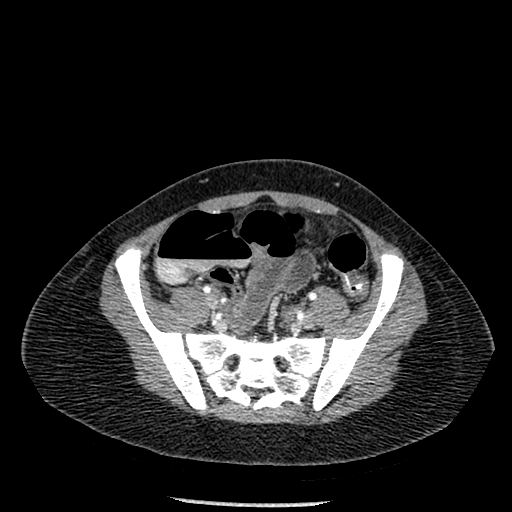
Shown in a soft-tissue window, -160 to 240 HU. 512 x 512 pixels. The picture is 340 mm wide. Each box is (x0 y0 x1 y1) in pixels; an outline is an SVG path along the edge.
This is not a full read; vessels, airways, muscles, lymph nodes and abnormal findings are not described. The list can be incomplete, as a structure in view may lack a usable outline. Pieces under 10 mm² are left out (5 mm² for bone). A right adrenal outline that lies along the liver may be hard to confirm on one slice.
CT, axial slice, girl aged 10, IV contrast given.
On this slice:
Large intestine: outline M193 208L232 212L235 216V233L251 247V259L243 268L216 266L180 285L163 283L154 270V252L158 239L172 220Z; (325 231 369 301)
Small intestine: outline M256 208L288 210L302 216L307 224L298 235V241L305 248L316 251L317 256L312 277L301 289L291 295L284 291L276 293L260 320L248 331L238 334L229 327L225 318L231 290L212 281L207 274L217 268H225L242 288L245 286L254 249L240 235L239 226L244 215Z
Gonad (ovary): (284 306 295 323)
Bones: outline M129 249L140 252L139 287L150 321L161 332L181 334L186 354L189 353L186 342L189 333H222L245 343L255 339V343L263 344L279 342L295 334L297 338H324L320 367L306 378L309 385L298 402L285 400L276 407L254 409L258 400L275 390L271 386L246 384L240 386L249 396L246 406L227 396H218L207 381L209 375L201 363L188 355L186 357L195 370L205 401L202 409L193 407L170 375L125 292L116 260Z with a hole M232 353L240 356V364L225 371L221 366Z with a hole M276 355L285 357L298 373L281 374L273 364L272 359Z; outline M384 254L394 255L402 261L400 282L395 298L379 325L368 338L339 390L317 410L313 404L314 393L323 367L328 361L334 338L352 339L359 337L366 330L374 314L381 292V258Z
Skin surface: outline M254 159L303 160L334 169L356 180L423 236L468 289L487 323L492 348L469 396L441 429L399 449L358 461L329 465H236L167 457L107 437L60 412L42 396L22 358V335L36 299L55 274L97 232L153 194L207 168Z